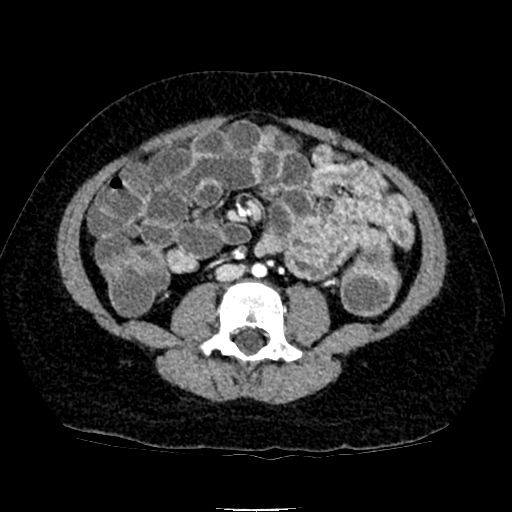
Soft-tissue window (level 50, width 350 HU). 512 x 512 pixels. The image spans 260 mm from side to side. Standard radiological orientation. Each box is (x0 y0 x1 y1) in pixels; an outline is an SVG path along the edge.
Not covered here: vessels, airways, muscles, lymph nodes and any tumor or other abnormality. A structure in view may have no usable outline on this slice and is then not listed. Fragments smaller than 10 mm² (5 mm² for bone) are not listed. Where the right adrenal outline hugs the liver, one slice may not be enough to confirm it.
Axial CT, 4-year-old male, IV contrast given.
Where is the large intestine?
Outline M134 160L145 164L149 190L144 199L143 213L136 222L139 231L133 244L154 248L163 254L169 283L155 293L153 303L146 311L125 317L110 303L106 281L96 264L95 239L86 217L100 188L125 164Z; outline M378 244H387L391 247L392 259L401 277L400 286L393 301L382 312L374 316L357 315L343 305L340 296V281L344 271L362 249Z.
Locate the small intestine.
Outline M238 120L274 126L299 137L303 143L300 151L305 156L314 146L325 144L352 158H361L379 171L389 189L400 193L411 208L410 221L415 229L411 248L407 251L391 242L363 245L330 276L320 280L303 279L286 268L280 253L261 258L254 253L267 222L269 205L259 188H227L209 209L216 212L222 222L232 221L246 226L251 232L250 238L242 243H225L218 252L201 259L195 271L173 272L166 252L177 244L174 242L159 248L147 245L141 237L145 201L151 190L147 161L162 148L185 146L206 130L220 129Z.
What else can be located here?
- Bones: outline M246 284H259L278 295L284 309L283 336L289 345L301 352L299 357L289 361L281 356L276 359L265 357L258 360H243L233 354L225 355L216 347L209 353H205L203 344L220 332L219 310L224 297L231 289Z with a hole M246 324L262 327L270 336L266 346L248 357L228 337L230 331Z
- Skin surface: outline M201 70L299 71L357 86L389 104L414 124L451 170L473 210L493 260L503 296V316L478 380L452 418L436 432L411 445L367 452L165 451L76 430L61 420L42 395L22 358L1 300V242L47 166L92 117L145 84Z